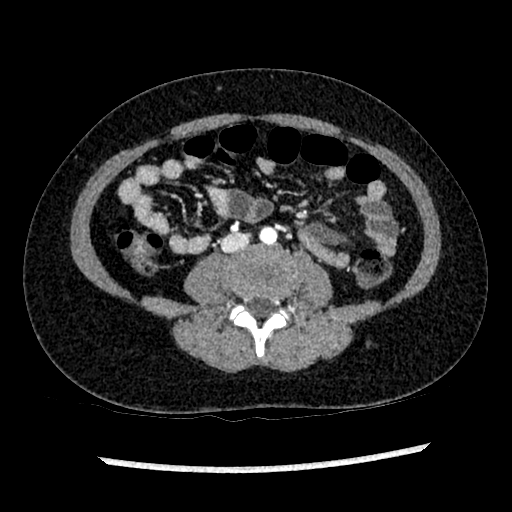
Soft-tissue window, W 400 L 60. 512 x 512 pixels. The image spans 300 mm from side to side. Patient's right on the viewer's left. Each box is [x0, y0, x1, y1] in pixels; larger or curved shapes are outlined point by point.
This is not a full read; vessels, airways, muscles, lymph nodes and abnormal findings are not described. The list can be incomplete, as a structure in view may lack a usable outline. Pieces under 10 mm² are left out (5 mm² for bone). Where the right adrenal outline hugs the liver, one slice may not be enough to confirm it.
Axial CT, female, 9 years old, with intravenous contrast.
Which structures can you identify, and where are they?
- Large intestine: [114, 222, 163, 276]; [352, 246, 393, 288]
- Small intestine: outline 237,123 254,125 258,134 255,146 241,153 235,166 228,167 222,164 212,152 200,167 186,168 176,178 164,177 154,185 139,186 142,192 151,194 152,208 163,214 170,228 165,235 141,224 134,216 132,207 119,198 120,183 131,177 139,164 158,165 171,158 180,160 180,146 191,136 205,134 215,138 220,129; [168, 233, 211, 254]; [203, 184, 274, 223]; outline 279,124 293,126 303,134 333,136 347,146 349,156 368,153 379,161 379,178 386,186 384,199 390,204 399,227 393,255 384,254 376,242 364,233 366,218 354,199 367,193 364,185 346,178 332,180 324,172 326,167 300,159 290,165 275,164 274,171 269,174 261,170 255,160 268,157 267,137 271,128; outline 313,222 318,222 329,226 345,234 352,241 350,244 326,246 327,248 335,251 345,252 348,255 349,261 343,268 334,267 322,261 306,249 299,241 297,231 301,227
- Bones: outline 237,306 243,307 244,310 255,320 256,326 259,329 262,328 265,323 275,313 279,313 280,310 284,311 287,315 286,324 282,327 274,328 270,332 270,335 265,339 263,355 257,355 255,349 255,340 250,330 245,326 239,326 235,324 234,321 230,318 232,310
- Skin surface: outline 239,68 300,70 329,76 360,88 403,117 434,150 460,186 481,233 487,264 487,294 483,316 472,342 454,366 433,384 394,403 356,410 251,409 209,414 157,414 126,409 94,397 69,379 41,346 24,298 24,251 36,206 58,167 99,120 135,95 179,78